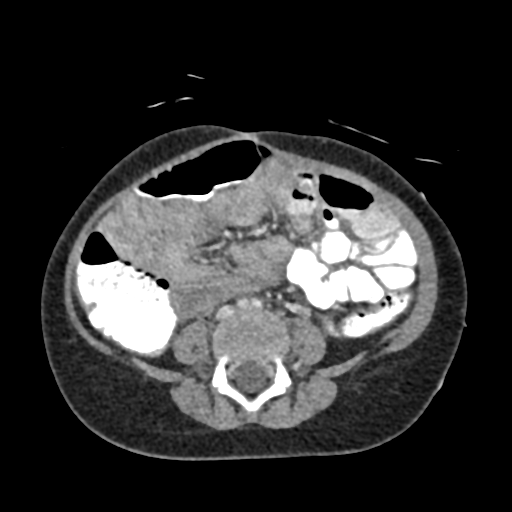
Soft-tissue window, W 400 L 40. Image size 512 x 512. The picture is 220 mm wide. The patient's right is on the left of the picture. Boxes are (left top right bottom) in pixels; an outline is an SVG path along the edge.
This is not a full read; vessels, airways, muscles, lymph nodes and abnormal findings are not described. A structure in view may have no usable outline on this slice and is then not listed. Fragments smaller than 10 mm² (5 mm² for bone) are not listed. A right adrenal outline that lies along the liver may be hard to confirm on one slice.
Axial CT, boy, 3 years old, contrast given.
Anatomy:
The small intestine is at outline M272 158L291 159L333 172L378 194L404 226L413 244L416 256L413 282L388 290L378 302L334 303L323 309L312 305L297 285L282 283L235 297L206 313L180 321L170 302L171 280L120 254L98 225L99 220L127 195H139L158 202L173 198L205 201L222 188L246 181Z. Large intestine at outline M95 227L105 234L122 258L170 282L168 300L176 324L166 347L155 357H145L113 343L95 330L82 309L74 283L75 266L85 237Z; outline M239 138L264 144L273 150L274 155L243 181L219 188L206 200L180 196L155 200L134 190L138 182L164 168L227 140Z; outline M403 287H411L413 289V300L410 306L378 331L360 337L337 339L329 336L322 330L319 323V316L321 314L343 319L359 307L380 303L388 292Z. The bones are at outline M224 356L227 357V360L223 365L226 374L227 384L248 402L254 401L275 382L274 380L277 371V363L275 360L276 358H279L282 366L287 373L290 383L285 388L283 393L268 398L255 410H248L231 396L221 393L218 388L212 384L216 367L220 359Z. The skin surface is at outline M199 125L218 127L241 136L293 132L327 136L353 144L378 156L400 173L427 199L446 224L459 250L465 272V323L441 386L419 417L397 436L363 451L339 455L174 460L135 453L103 439L89 429L67 404L50 368L41 326L42 283L54 246L84 198L117 162L152 138Z.